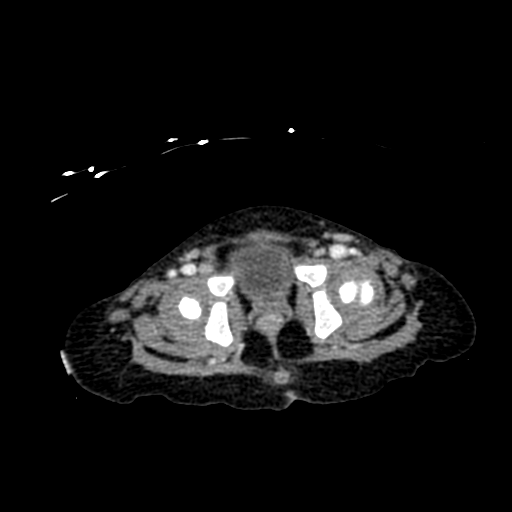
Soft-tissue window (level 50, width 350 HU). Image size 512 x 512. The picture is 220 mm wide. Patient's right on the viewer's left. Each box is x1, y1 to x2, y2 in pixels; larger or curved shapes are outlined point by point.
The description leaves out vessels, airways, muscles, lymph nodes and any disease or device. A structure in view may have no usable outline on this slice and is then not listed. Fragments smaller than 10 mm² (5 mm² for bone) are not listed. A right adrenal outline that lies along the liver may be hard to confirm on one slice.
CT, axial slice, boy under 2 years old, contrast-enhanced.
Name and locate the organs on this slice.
Head of the right femur at x1=178 y1=296 x2=202 y2=320. The bladder is at outline [253, 245, 279, 246, 291, 253, 290, 292, 284, 302, 254, 304, 246, 297, 238, 284, 228, 257, 233, 250]. Rectum at x1=248 y1=305 x2=291 y2=337. Head of the left femur: x1=339 y1=278 x2=374 y2=308. Remaining bones at x1=205 y1=302 x2=232 y2=346; x1=208 y1=276 x2=233 y2=296; x1=295 y1=265 x2=326 y2=287; x1=313 y1=290 x2=341 y2=338. The body surface (skin) is at outline [259, 205, 286, 206, 322, 216, 434, 268, 453, 284, 471, 311, 474, 321, 471, 343, 460, 354, 422, 367, 367, 396, 340, 403, 302, 404, 271, 411, 189, 405, 157, 397, 117, 402, 91, 393, 72, 378, 64, 365, 63, 343, 70, 323, 82, 309, 125, 286, 205, 224, 230, 212].